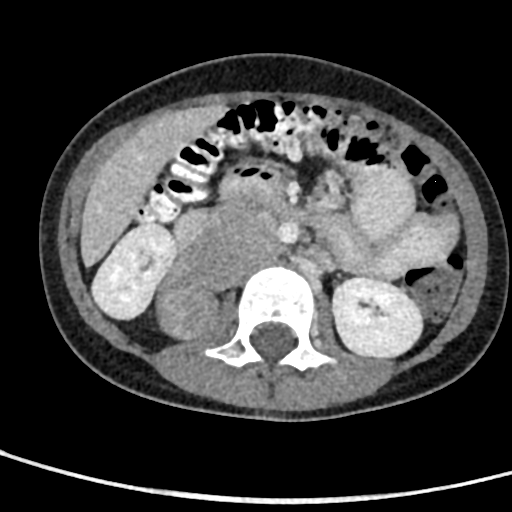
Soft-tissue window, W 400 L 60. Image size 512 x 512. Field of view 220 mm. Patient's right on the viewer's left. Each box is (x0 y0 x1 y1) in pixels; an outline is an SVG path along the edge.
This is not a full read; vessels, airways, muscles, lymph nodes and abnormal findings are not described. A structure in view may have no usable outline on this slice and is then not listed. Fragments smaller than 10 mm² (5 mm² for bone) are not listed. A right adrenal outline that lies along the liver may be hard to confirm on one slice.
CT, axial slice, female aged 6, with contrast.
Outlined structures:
The liver is at outline M214 104L223 106L221 113L202 131L176 148L109 248L96 262L85 265L81 249L84 209L90 187L108 158L150 122L181 110Z. Right kidney: outline M149 223L162 226L172 236L176 244L175 257L155 286L148 305L140 313L127 319L113 317L104 312L94 299V278L117 243L133 229Z. Large intestine at outline M254 99H289L336 106L392 128L415 142L435 163L449 186L454 210L439 212L423 202L413 181L379 140L337 126L320 125L313 131L316 154L307 155L299 162L291 161L284 154L264 151L255 140L247 148L226 145L222 149L224 157L209 179L211 193L207 198L184 202L178 216L169 222L137 221L135 213L149 187L168 172L176 152L186 142L204 133L227 109Z; outline M454 252L460 253L464 258L463 277L447 315L442 321L433 322L426 317L405 287L402 276L410 268L435 262Z. Duodenum: outline M241 163L261 164L277 170L281 176L282 189L286 201L304 209L307 212L305 218L297 220L285 219L264 202L252 197L222 198L218 193V188L224 174L230 167Z. The spinal canal is at (254 323 293 357). The small intestine is at outline M322 127L375 140L411 183L418 212L457 216L459 235L454 247L436 259L407 267L396 279L360 275L340 267L332 257L325 238L307 224L308 215L313 211L342 214L351 211V189L346 177L316 146L315 133Z. Left kidney: outline M353 278L390 284L414 303L421 315L422 328L408 349L393 357L373 358L353 352L344 343L334 322L332 300L337 287Z. Bones at outline M271 267L291 270L306 282L312 294L313 310L309 342L315 351L333 359V362L308 366L303 370L280 363L298 346L299 339L289 325L273 320L255 325L248 336L259 360L236 366L206 354L207 349L221 347L232 340L239 325L238 311L247 282L261 270Z. Skin surface at outline M262 52L292 53L328 60L396 86L441 117L464 141L485 172L510 230L507 234L510 304L482 356L467 372L445 387L400 405L328 420L270 422L227 417L165 405L128 392L88 367L61 335L44 292L38 232L46 185L66 146L100 110L156 78L215 58Z.